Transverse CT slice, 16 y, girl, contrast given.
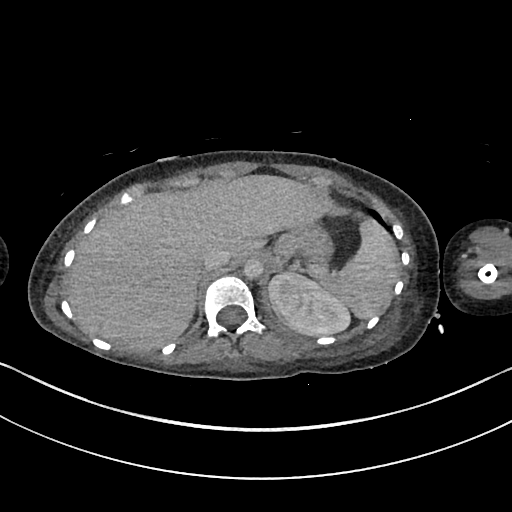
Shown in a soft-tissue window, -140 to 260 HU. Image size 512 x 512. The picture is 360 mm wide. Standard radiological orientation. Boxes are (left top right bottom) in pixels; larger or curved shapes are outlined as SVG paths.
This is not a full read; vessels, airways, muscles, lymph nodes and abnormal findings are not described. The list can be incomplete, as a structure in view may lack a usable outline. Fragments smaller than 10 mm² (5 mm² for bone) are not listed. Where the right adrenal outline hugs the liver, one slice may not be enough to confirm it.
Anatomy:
Liver at outline M258 175L283 178L314 188L327 197L331 207L313 221L271 233L264 246L254 253L235 255L224 248L207 252L201 263L193 316L175 339L161 347L126 351L92 337L80 328L67 298L68 276L79 247L105 216L144 196L201 190Z. Spinal canal at (217 305 247 329). The left kidney is at outline M285 271L308 278L339 300L349 313L348 326L341 331L324 336H309L289 328L275 313L268 295L271 279Z. Esophagus at (273 233 296 257). Left adrenal gland at (287 265 305 273). Stomach at (294 224 334 263). Spleen at outline M368 219L378 223L390 235L397 247L400 265L386 311L381 315L359 318L338 297L315 281L306 271V267L312 263H321L331 269H343L360 250L362 244L359 227Z. Skeleton at (62 301 71 317); (64 250 74 265); (84 220 95 233); (93 339 110 349); (122 194 131 203); (162 343 175 354); outline M225 277L237 278L247 287L253 301L255 317L263 326L260 331L248 329L238 333L236 331L237 329L248 318V314L241 305L232 304L224 305L215 315L216 323L225 330H220L216 335H208L209 323L205 310L206 292L214 282Z; (318 337 334 344); (368 317 378 327); (394 226 401 238); (395 281 402 293); (402 253 409 263); (478 263 497 283). Outer skin contour at (1 241 8 281); outline M214 150L303 152L333 158L375 174L402 190L424 212L436 235L440 262L451 238L468 224L489 218L511 222V312L504 315L467 313L451 303L442 285L438 293L437 313L427 322V328L417 342L395 359L371 369L348 373H311L301 368L294 375L277 379L228 380L154 373L109 361L47 331L30 308L28 283L36 256L57 224L90 194L128 170L169 156Z.